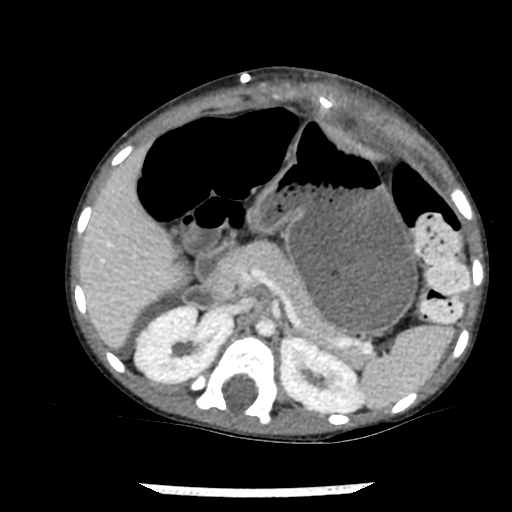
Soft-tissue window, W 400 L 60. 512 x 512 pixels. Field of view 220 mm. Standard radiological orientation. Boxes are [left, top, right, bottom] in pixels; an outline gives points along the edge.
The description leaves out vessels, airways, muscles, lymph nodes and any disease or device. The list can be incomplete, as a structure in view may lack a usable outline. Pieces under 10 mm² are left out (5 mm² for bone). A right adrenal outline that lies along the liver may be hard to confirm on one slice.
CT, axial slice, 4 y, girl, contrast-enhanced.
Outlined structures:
- Spinal canal: outline 234,375 245,375 250,377 255,382 257,387 257,395 254,400 248,406 239,411 233,411 229,407 222,391 223,383 229,377
- Liver: outline 148,140 133,184 133,198 139,210 187,263 191,278 181,289 145,305 134,317 125,343 112,348 102,339 88,313 79,276 80,257 103,188 123,161; outline 323,121 329,123 340,131 354,138 383,150 387,154 381,158 374,158 343,145 329,134 324,127; 22.8 cm²
- Spleen: outline 417,326 451,326 454,328 454,334 429,377 416,390 385,407 368,408 360,385 362,370 375,359 386,355 400,333; 8.5 cm²
- Stomach: outline 311,118 316,118 337,143 375,164 411,246 417,274 415,292 403,314 378,331 352,333 342,330 328,322 316,309 286,247 286,229 296,217 294,213 268,232 259,230 254,221 256,205 293,159 298,136; 38.5 cm²
- Pancreas: outline 248,244 273,250 289,262 315,312 342,334 340,337 334,337 333,343 339,348 354,347 360,350 367,359 365,365 356,369 331,351 296,333 300,323 294,306 288,296 259,267 253,266 243,284 233,291 222,291 216,286 214,275 220,263 231,253; 8.3 cm²
- Duodenum: outline 227,240 233,240 239,247 226,255 218,263 213,273 212,283 222,295 219,304 215,307 201,310 192,303 182,303 181,296 184,290 189,286 201,283 194,272 196,255 202,251 208,252; 3.3 cm²
- Small intestine: outline 213,196 245,205 245,230 241,232 230,230 212,248 190,254 180,243 178,224 182,218; 4.9 cm²
- Large intestine: outline 267,105 293,108 299,115 300,124 289,161 265,189 245,201 211,195 179,219 168,223 155,222 142,210 135,197 135,181 144,155 158,134 197,115 230,114; outline 400,159 406,160 432,182 462,221 470,291 465,319 459,326 421,321 414,316 422,278 410,236 389,191 392,168; 39.4 cm²
- Right kidney: outline 183,305 195,306 198,320 209,310 223,309 233,319 233,330 220,346 213,363 201,374 182,383 152,381 133,363 136,338 155,317; 10.7 cm²
- Left kidney: outline 287,336 304,338 353,369 363,394 363,407 348,413 321,413 292,399 280,379 280,343; 8.6 cm²
- Bones: [75, 286, 86, 312]; [78, 207, 91, 232]; [107, 353, 123, 372]; [112, 146, 131, 165]; [192, 376, 205, 389]; outline 247,337 259,340 270,350 273,357 273,382 276,394 268,412 269,420 266,423 262,423 257,416 248,415 245,412 256,400 258,387 255,380 244,372 231,375 221,385 225,402 224,409 214,406 203,409 196,403 206,391 210,376 228,347 236,340; [329, 414, 348, 424]; [392, 393, 416, 412]; [452, 190, 471, 218]; [454, 330, 468, 356]; [472, 260, 482, 285]
- Skin surface: outline 276,66 320,70 356,80 390,98 413,116 437,140 459,172 481,219 488,251 488,286 479,328 467,359 442,393 405,421 313,443 269,442 223,435 173,422 146,409 115,386 90,359 74,330 66,300 65,261 72,219 90,176 110,147 142,118 197,86 237,72